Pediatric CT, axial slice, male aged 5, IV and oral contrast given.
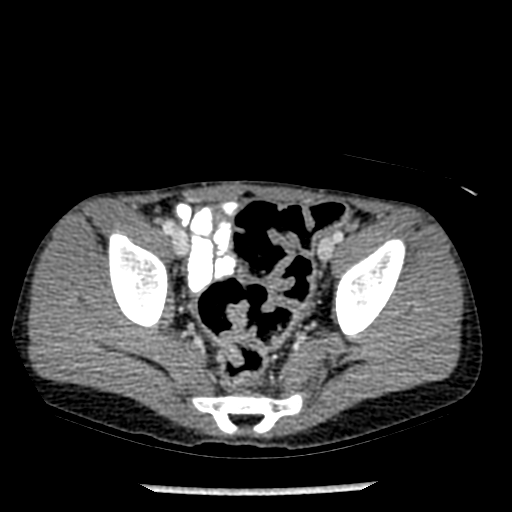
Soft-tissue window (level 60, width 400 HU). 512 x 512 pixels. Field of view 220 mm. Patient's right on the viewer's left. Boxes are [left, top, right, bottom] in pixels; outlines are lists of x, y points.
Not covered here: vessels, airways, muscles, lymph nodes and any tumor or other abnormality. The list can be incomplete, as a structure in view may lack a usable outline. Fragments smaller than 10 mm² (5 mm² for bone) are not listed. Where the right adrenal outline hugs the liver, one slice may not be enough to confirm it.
Anatomy:
Small intestine at outline 181,200 186,200 190,204 230,201 240,204 230,220 228,232 229,250 236,267 233,275 216,276 194,290 189,287 187,266 192,236 183,226 176,212 177,203; about 7.0 cm² on this slice. The large intestine is at outline 259,197 282,203 335,200 348,204 350,215 344,225 318,238 314,252 316,291 313,305 288,331 283,347 267,354 264,379 229,391 220,378 219,347 206,337 190,314 188,298 209,283 238,273 240,262 231,243 232,220 241,207; about 30.5 cm² on this slice. Skeleton: outline 117,233 153,254 165,268 167,279 165,301 161,315 151,326 143,326 132,321 124,314 116,300 110,278 109,244 110,237; outline 296,394 301,397 299,410 293,414 280,416 264,432 258,432 254,429 264,418 262,413 229,412 227,417 236,429 228,433 218,426 214,417 209,412 199,410 193,402 194,398 219,398 227,396 263,397 272,400 284,400; outline 390,240 399,240 404,247 403,261 394,288 374,319 355,335 348,335 340,327 335,309 338,285 349,269. The outer skin contour is at outline 216,180 278,182 329,192 376,196 413,204 430,214 445,231 460,257 477,309 482,358 479,373 469,391 446,407 404,423 354,439 296,450 175,445 112,429 51,404 36,386 24,363 13,325 25,274 42,239 64,214 91,196.